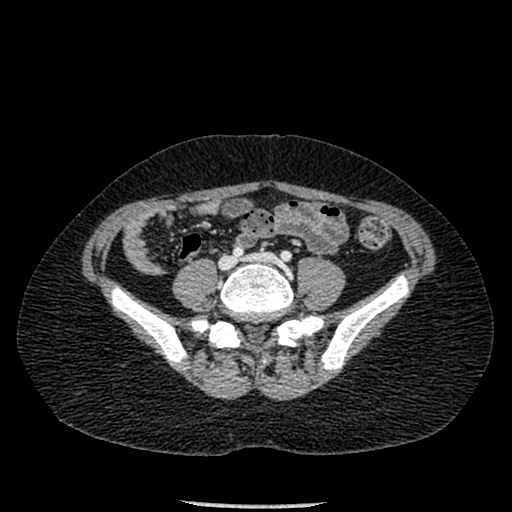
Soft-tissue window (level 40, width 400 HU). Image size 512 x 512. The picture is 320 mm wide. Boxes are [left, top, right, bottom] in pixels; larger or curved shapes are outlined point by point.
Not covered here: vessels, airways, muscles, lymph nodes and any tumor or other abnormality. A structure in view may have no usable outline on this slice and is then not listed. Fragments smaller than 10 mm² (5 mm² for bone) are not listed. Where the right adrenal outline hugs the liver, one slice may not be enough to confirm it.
Pediatric CT, axial slice, 11 y, boy, contrast-enhanced.
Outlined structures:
- Small intestine: outline 234,197 249,200 265,210 281,200 336,205 346,214 349,236 330,255 315,254 299,238 286,235 266,237 250,247 239,248 233,244 241,231 238,216 190,213 167,220 156,218 144,226 143,252 161,267 158,273 141,272 126,258 122,232 137,215 176,203; [176, 231, 203, 261]
- Large intestine: [357, 216, 392, 249]
- Bones: outline 117,288 144,309 163,320 173,328 185,352 184,356 178,361 169,359 156,339 141,324 114,305 112,301 112,293; [192, 320, 207, 331]; [210, 322, 239, 347]; outline 254,264 275,270 287,281 293,294 287,306 270,311 234,311 227,307 221,298 224,284 238,269; outline 309,317 319,318 323,321 323,323 318,329 316,329 309,335 303,333 300,336 293,338 292,339 295,343 294,345 285,345 279,342 280,335 277,330 279,326 290,320 296,320 300,322; outline 401,276 405,278 407,283 407,292 405,295 377,313 360,329 346,350 342,364 339,367 326,368 322,357 344,318 382,294
- Skin surface: outline 215,134 289,134 341,146 401,178 455,228 473,255 485,285 493,315 493,344 477,383 459,410 440,430 413,443 363,453 318,456 248,448 199,457 156,453 108,443 70,427 52,410 24,363 16,336 22,298 37,264 65,226 126,170 168,146